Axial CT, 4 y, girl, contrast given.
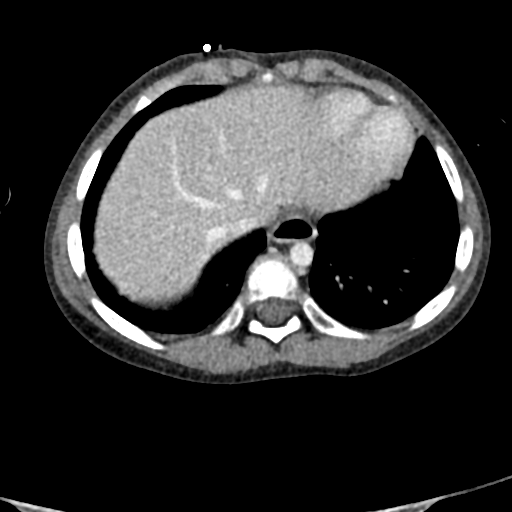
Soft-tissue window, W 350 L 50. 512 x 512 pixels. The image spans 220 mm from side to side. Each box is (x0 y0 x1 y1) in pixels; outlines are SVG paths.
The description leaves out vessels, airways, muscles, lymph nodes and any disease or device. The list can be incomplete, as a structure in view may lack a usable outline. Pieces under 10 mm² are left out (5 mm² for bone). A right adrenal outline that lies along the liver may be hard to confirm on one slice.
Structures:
The right lung is at outline M183 86H209L217 90L149 117L133 133L99 195L89 253L121 298L146 311L166 314L183 308L194 299L206 272L225 250L256 234L262 235L263 247L247 266L235 297L213 321L197 331L145 327L110 307L100 297L88 274L81 228L90 184L114 138L138 113L165 93Z. The liver is at outline M252 84L311 86L319 127L332 153L362 185L387 187L356 205L329 214L286 211L279 212L269 223L257 216L221 223L205 235L201 268L181 297L160 307L127 297L98 262L95 221L104 192L132 140L145 123L163 112L197 104L228 90Z. Spinal canal: (256 298 290 325). Esophagus at (271 215 316 242). Left lung: outline M420 139H425L433 151L455 206L457 242L449 274L436 293L395 321L381 325L345 321L328 311L310 286L318 239L322 236L320 226L327 221L339 224L373 219L404 179Z with a hole M337 271L346 287L344 294L333 281Z. The heart is at outline M322 87L362 92L375 105L396 107L403 112L413 129L415 143L399 178L384 184L368 185L338 158L326 139L315 106V93Z. Skeleton at (67 224 84 275); (77 150 100 199); outline M93 299L97 300L120 317L135 326L153 342L160 345L161 347L153 348L144 345L120 333L113 328L98 313L92 302Z; (135 96 150 110); (215 300 244 333); (249 261 294 300); outline M293 317H296L299 321V326L297 329L284 335L276 342L263 334L256 333L250 330V323L252 321L258 322L265 328H278L285 326Z; outline M308 298L311 299L322 312L337 323L349 330L360 334L362 337H346L327 334L318 331L312 324L310 318L302 306Z; outline M451 287L454 288L453 293L443 309L429 321L420 326L413 327L418 312L430 301Z; outline M438 147H440L449 156L455 166L461 184V199H459L452 190L438 156Z; (456 228 472 269). The outer skin contour is at outline M219 48L265 53L329 50L354 56L396 76L435 113L477 179L491 232L487 267L477 296L452 329L430 345L394 363L359 375H305L222 385L178 379L137 367L105 353L72 326L48 284L44 267V236L54 197L76 151L110 103L143 74L183 54Z.